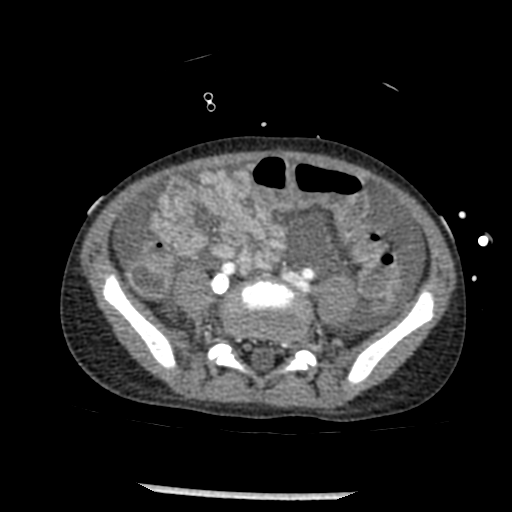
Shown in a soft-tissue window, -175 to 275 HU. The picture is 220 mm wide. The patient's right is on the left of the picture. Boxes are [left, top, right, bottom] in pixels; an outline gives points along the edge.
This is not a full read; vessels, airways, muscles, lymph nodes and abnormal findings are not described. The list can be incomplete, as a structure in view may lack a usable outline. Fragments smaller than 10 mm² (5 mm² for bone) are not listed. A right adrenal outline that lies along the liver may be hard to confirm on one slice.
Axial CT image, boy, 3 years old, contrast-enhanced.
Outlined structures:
Large intestine: [127, 238, 173, 297]; outline 269,155 336,168 360,177 368,198 368,217 395,255 399,266 399,292 391,305 377,311 360,294 357,278 362,267 342,241 330,210 312,205 297,206 288,211 268,207 257,200 250,184 250,171 258,160. Small intestine: outline 249,162 252,162 248,172 251,195 271,211 287,238 284,253 271,270 255,267 242,275 234,259 219,258 207,247 191,257 181,257 150,230 149,216 157,208 156,202 170,175 182,176 198,185 198,173 202,170 214,173 223,169 229,174. The bones are at outline 111,275 116,279 123,294 136,311 167,340 174,361 172,366 166,367 154,357 145,341 129,321 104,297 103,290 106,279; [208, 343, 243, 369]; [242, 281, 293, 308]; [286, 350, 316, 370]; outline 423,292 428,292 431,295 433,302 431,318 401,338 383,355 362,380 355,383 350,381 348,377 358,356 370,345 394,329 409,314. Skin surface at outline 240,136 320,138 359,150 401,175 448,222 464,277 465,331 451,374 430,398 407,411 355,422 308,418 243,419 132,401 101,386 78,364 64,336 60,298 72,245 91,207 122,180 155,160 195,144.